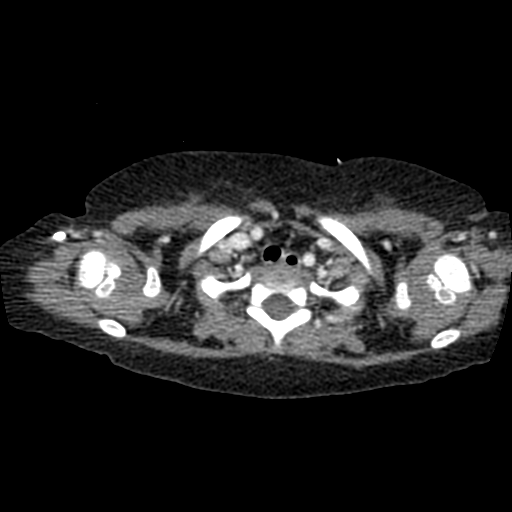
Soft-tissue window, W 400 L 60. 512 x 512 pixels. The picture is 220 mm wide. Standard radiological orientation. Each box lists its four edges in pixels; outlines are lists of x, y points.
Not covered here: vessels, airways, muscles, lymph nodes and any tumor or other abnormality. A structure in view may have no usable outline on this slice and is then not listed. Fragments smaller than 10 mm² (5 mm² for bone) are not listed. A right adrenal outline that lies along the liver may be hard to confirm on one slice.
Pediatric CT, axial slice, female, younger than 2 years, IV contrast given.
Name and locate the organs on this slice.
Spinal canal: left=263, top=294, right=295, bottom=319. Esophagus at left=265, top=253, right=300, bottom=268. Bones: left=79, top=251, right=120, bottom=297; left=99, top=320, right=124, bottom=336; left=143, top=267, right=159, bottom=297; left=201, top=276, right=245, bottom=298; outline (228, 216) (238, 217) (241, 220) (237, 226) (203, 249) (202, 239) (208, 229) (218, 220); outline (250, 306) (258, 309) (260, 308) (270, 318) (278, 321) (285, 319) (301, 308) (308, 310) (310, 316) (307, 321) (286, 332) (280, 339) (279, 343) (277, 344) (272, 333) (247, 312) (247, 309); left=310, top=282, right=358, bottom=306; outline (322, 218) (330, 218) (336, 220) (343, 224) (356, 237) (367, 258) (367, 262) (369, 264) (368, 269) (349, 249) (322, 225) (320, 221); left=396, top=282, right=410, bottom=308; left=427, top=255, right=470, bottom=303; left=432, top=330, right=459, bottom=347. Skin surface at outline (194, 149) (273, 152) (318, 161) (384, 156) (419, 164) (471, 187) (510, 218) (510, 304) (490, 353) (471, 367) (420, 383) (342, 395) (268, 399) (201, 390) (139, 374) (90, 351) (22, 329) (11, 320) (1, 303) (4, 299) (0, 271) (1, 240) (46, 216) (76, 210) (97, 184) (136, 161) (165, 152).